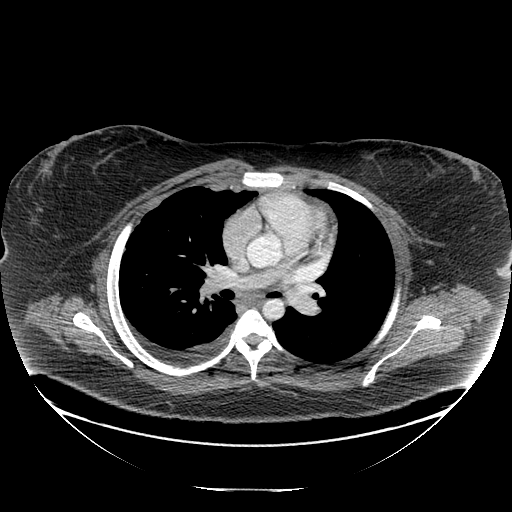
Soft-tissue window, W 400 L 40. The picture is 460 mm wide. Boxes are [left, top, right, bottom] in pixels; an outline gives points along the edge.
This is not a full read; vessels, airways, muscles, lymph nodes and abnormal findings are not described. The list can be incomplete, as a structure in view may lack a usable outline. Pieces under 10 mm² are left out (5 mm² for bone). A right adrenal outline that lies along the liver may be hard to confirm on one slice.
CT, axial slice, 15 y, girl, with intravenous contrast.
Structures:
Vertebral canal: [245, 333, 261, 345]
Right lung: outline 193,186 213,192 245,190 254,195 223,221 222,247 227,262 211,264 207,257 203,265 197,265 205,274 198,288 200,304 207,301 211,311 214,296 230,290 235,319 210,341 173,349 149,339 131,323 121,305 119,278 127,242 145,214 173,194 with a hole 171,287 178,289 171,293 169,290
Left lung: outline 316,190 339,192 365,206 386,233 394,260 391,300 377,331 355,353 328,362 311,361 295,355 279,341 273,326 289,307 311,317 323,310 319,300 327,296 327,291 318,280 333,258 339,238 339,219 327,201 311,193
Heart: outline 266,192 302,192 324,201 331,208 337,222 336,239 328,264 318,277 281,289 265,290 248,287 236,276 223,246 225,222 244,203
Right breast: outline 122,124 141,125 180,140 211,146 222,156 171,175 145,189 82,241 42,250 4,246 2,217 5,197 17,171 56,143 85,132
Left breast: outline 359,139 399,140 443,148 492,170 502,185 510,223 511,261 507,269 493,277 476,277 459,271 381,195 343,173 310,165 300,157 302,151 317,142
Bone: outline 78,313 83,313 90,319 92,323 101,331 110,347 131,362 131,367 116,356 99,335 93,331 91,332 85,330 74,323 73,318; outline 127,226 130,227 130,230 119,259 117,293 124,320 138,344 159,362 173,368 187,370 217,357 229,344 242,315 248,310 255,310 271,329 281,349 272,345 258,361 253,379 248,360 235,345 217,362 183,375 160,371 145,363 129,349 114,325 107,295 110,258 116,241 with a hole 253,331 268,338 258,345 257,350 251,351 242,338; [243, 173, 282, 186]; outline 330,182 355,191 365,198 369,202 371,207 347,193 329,187; outline 409,338 409,341 399,351 385,358 378,365 374,372 374,378 365,385 364,380 373,368 373,366 396,350; outline 397,298 397,309 394,319 386,333 379,339 379,335; outline 426,315 431,315 440,320 439,329 424,328 419,329 413,333 412,331 416,327 416,323 423,316
Body surface (skin): outline 119,124 146,126 191,142 306,144 388,138 450,150 490,169 500,182 511,224 511,280 500,332 482,372 462,393 441,393 382,415 280,423 203,423 150,417 114,407 57,381 32,375 18,350 2,296 1,220 7,186 12,176 45,148 77,134; [61, 410, 69, 416]; outline 440,409 444,409 444,413 439,418 433,421 429,420 429,417 434,412